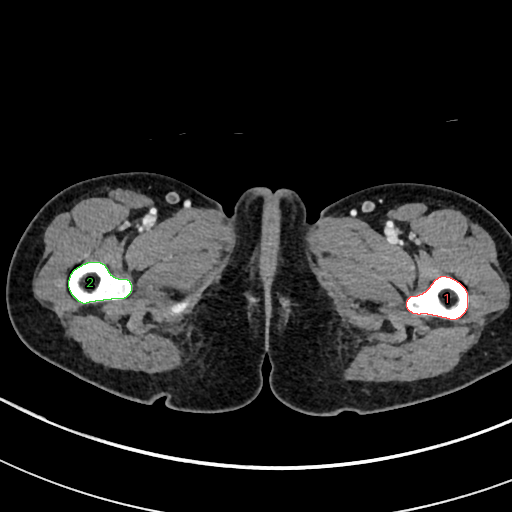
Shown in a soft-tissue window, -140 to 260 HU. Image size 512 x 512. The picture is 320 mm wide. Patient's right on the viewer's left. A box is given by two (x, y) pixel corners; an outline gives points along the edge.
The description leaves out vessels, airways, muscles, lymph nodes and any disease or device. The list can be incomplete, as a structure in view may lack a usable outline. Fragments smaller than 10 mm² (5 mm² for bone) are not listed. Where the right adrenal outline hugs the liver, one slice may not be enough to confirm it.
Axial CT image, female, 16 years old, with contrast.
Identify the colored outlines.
1: upper left femur
2: upper right femur
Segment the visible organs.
Upper right femur: (68, 262)-(131, 303). Upper left femur: (406, 276)-(467, 319). The remaining bones are at (173, 304)-(185, 311). Body surface (skin): outline (122, 172) (151, 172) (168, 176) (225, 207) (232, 206) (253, 188) (281, 188) (296, 194) (312, 214) (355, 192) (394, 182) (438, 186) (474, 200) (511, 233) (510, 367) (448, 395) (408, 407) (364, 415) (345, 412) (324, 417) (297, 411) (268, 391) (230, 411) (179, 411) (158, 402) (137, 403) (123, 399) (51, 365) (24, 344) (10, 320) (6, 305) (6, 278) (12, 256) (32, 219) (59, 192) (84, 180).